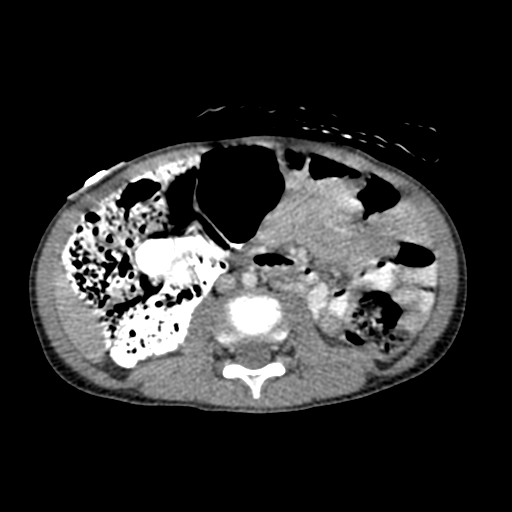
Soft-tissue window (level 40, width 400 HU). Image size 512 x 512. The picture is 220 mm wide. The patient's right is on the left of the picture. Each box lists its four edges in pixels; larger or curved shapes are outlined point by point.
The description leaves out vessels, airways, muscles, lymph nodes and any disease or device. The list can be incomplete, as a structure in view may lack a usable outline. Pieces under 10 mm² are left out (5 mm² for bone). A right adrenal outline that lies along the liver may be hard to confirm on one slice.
Transverse CT slice, boy, 2 years old, with intravenous and oral contrast.
Structures:
Liver at outline (55, 260) (58, 261) (74, 295) (95, 317) (103, 335) (103, 346) (97, 353) (89, 355) (81, 351) (72, 341) (58, 317) (52, 283) (52, 271). Large intestine at outline (235, 142) (284, 144) (349, 162) (396, 186) (401, 191) (401, 201) (386, 213) (364, 219) (354, 195) (364, 183) (362, 179) (315, 181) (308, 171) (293, 171) (285, 180) (284, 198) (253, 239) (225, 258) (227, 269) (215, 277) (191, 312) (181, 345) (170, 353) (143, 359) (132, 369) (120, 367) (110, 356) (95, 312) (76, 294) (64, 271) (61, 253) (68, 236) (86, 210) (134, 177) (190, 150); outline (367, 290) (380, 290) (391, 296) (404, 309) (396, 325) (413, 331) (413, 337) (407, 348) (400, 355) (387, 361) (363, 353) (347, 344) (340, 336) (340, 327) (345, 315) (354, 306) (359, 295). Small intestine: outline (300, 172) (312, 184) (356, 181) (358, 183) (350, 197) (359, 210) (362, 223) (375, 222) (392, 214) (408, 199) (423, 214) (436, 241) (438, 273) (432, 308) (419, 333) (412, 326) (400, 324) (408, 310) (402, 301) (382, 287) (369, 286) (357, 293) (344, 312) (338, 323) (337, 337) (330, 337) (318, 325) (305, 295) (286, 289) (271, 290) (256, 269) (231, 267) (232, 255) (247, 249) (286, 202) (289, 178). The bones are at left=219, top=335, right=230, bottom=345; outline (276, 362) (279, 362) (284, 367) (284, 372) (281, 375) (273, 375) (267, 377) (262, 382) (259, 388) (259, 396) (256, 398) (254, 397) (251, 387) (243, 379) (240, 377) (227, 378) (223, 374) (223, 369) (230, 364) (237, 364) (245, 368) (254, 370); left=229, top=296, right=280, bottom=334; left=277, top=332, right=285, bottom=339. Skin surface: outline (263, 133) (270, 136) (311, 134) (345, 142) (414, 178) (437, 198) (457, 230) (466, 265) (463, 316) (444, 354) (422, 373) (387, 389) (340, 403) (273, 413) (133, 404) (90, 394) (62, 378) (48, 361) (38, 339) (30, 308) (29, 276) (37, 246) (66, 200) (97, 173) (153, 150) (187, 143) (188, 140).